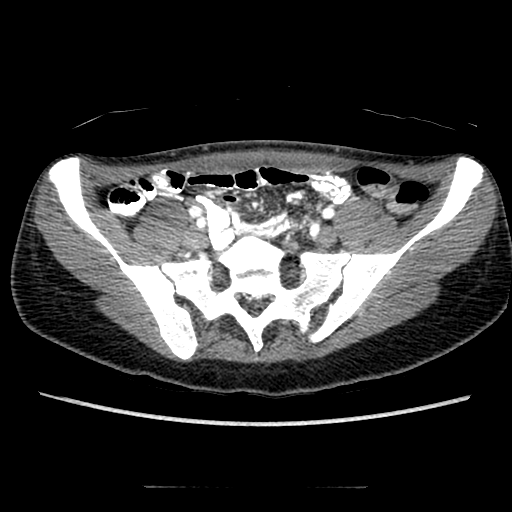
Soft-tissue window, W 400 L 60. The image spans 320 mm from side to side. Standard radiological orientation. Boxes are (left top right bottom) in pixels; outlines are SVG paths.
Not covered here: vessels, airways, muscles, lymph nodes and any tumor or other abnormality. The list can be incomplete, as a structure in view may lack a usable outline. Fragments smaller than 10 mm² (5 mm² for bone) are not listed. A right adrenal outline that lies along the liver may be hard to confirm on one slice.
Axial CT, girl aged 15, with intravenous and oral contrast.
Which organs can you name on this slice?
Large intestine and small intestine.
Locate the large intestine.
At (105 174 158 219); outline M365 165L379 168L403 180L420 181L428 184L433 191L430 201L422 208L406 215H393L383 200L372 197L354 183V172L359 167Z.
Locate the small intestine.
Outline M258 166L343 176L349 180L353 195L344 202L333 204L309 191L303 201L288 203L285 199L287 193L306 186L237 192L238 201L233 209L248 222L258 223L287 209L291 214V225L285 233L271 237L242 234L224 248L215 250L208 234L204 210L196 203L166 197L149 174L163 169L202 174L232 173Z.
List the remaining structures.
Bones: outline M70 158L79 162L81 197L91 221L126 264L160 267L166 262L196 260L203 254L210 262L209 287L216 293L231 284L230 271L219 256L244 236L253 235L283 253L278 265L279 282L291 290L304 281L301 256L305 252L393 253L437 215L448 195L458 160L474 161L482 173L462 208L448 222L417 239L360 306L318 341H313L311 336L321 327L330 306L342 294L341 283L323 302L310 310L305 330L293 319L270 321L261 332V346L257 350L233 315L223 313L208 319L190 299L176 293L174 301L188 313L197 343L193 353L183 359L163 339L145 300L116 259L66 211L50 178V170L58 162Z with a hole M238 291L254 297L270 293L274 300L257 317H252L235 299Z
Skin surface: outline M231 140H296L393 154L431 156L462 153L476 158L494 178L510 220V297L504 309L468 342L414 369L382 379L287 397L207 393L130 375L61 347L39 336L24 323L12 297V257L30 193L50 163L71 153L133 156Z